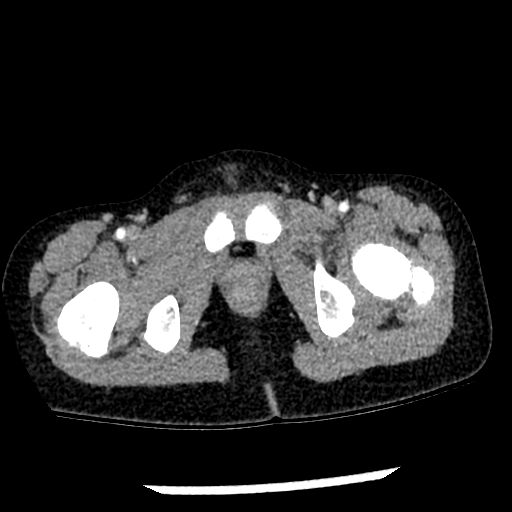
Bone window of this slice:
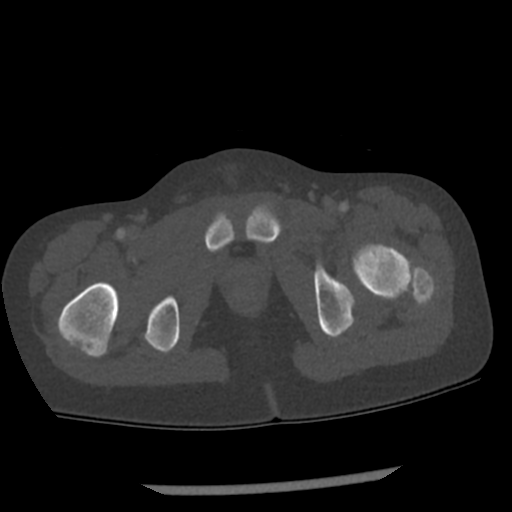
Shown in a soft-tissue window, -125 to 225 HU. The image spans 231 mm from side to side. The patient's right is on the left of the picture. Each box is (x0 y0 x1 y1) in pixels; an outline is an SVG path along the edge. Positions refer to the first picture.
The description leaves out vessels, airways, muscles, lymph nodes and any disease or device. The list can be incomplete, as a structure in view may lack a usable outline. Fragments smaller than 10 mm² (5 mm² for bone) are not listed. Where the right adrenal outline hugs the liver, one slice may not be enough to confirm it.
Transverse CT slice, male, 4 years old, contrast-enhanced.
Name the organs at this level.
Right proximal femur and left proximal femur.
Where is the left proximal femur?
Outline M364 243H380L389 246L402 254L414 266L427 270L434 284L433 294L429 301L416 307L413 304L415 300L413 295L407 290L395 297L385 298L366 289L357 278L351 261L353 250Z.
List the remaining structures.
Right proximal femur: outline M98 282H105L113 287L117 294L118 312L105 352L98 356H89L77 351L64 339L59 329V317L69 301L87 287Z
Other bones: (144 295 180 352); (204 212 234 251); (245 205 281 243); (313 263 354 337)
Skin surface: outline M235 149L276 154L326 172L405 174L427 180L443 190L467 221L479 257L491 317V344L482 365L457 383L404 401L332 417L277 421L251 427L152 425L75 415L51 405L26 366L1 301V269L17 242L32 226L50 215L71 208L136 197L185 163Z